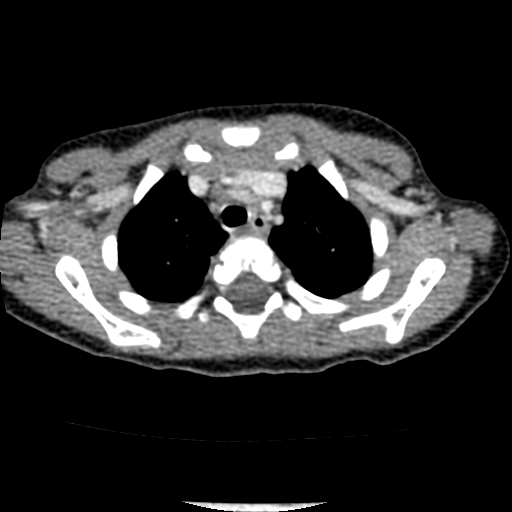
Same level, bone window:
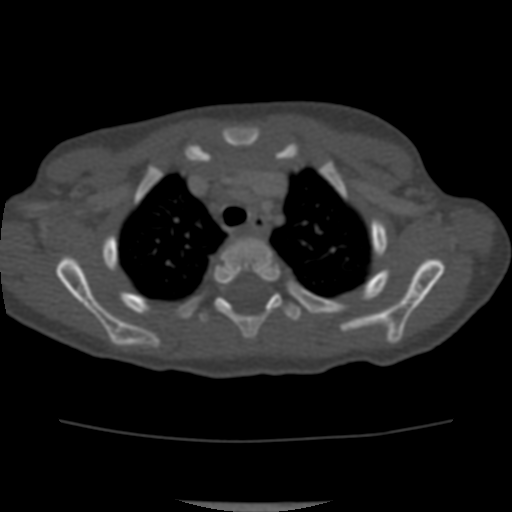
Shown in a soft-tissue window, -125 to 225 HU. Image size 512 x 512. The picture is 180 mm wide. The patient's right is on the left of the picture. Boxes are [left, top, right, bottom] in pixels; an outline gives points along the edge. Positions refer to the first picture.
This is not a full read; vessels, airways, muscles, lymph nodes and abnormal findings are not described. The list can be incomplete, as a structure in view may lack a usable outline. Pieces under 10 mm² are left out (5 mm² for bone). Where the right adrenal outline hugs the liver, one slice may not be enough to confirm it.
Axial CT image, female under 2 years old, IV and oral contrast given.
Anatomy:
The vertebral canal is at [229, 276, 267, 309]. Right lung: outline 173,173 185,181 189,192 204,205 226,235 207,257 201,281 190,294 174,300 152,299 134,286 120,264 120,231 127,217 146,195 165,176. The left lung is at outline 305,168 313,169 358,214 369,241 369,265 363,282 331,297 305,287 270,242 273,230 286,222 284,202 290,176. The thymus is at [218, 151, 272, 168]. Esophagus at [252, 216, 265, 229]. Bone: outline 66,256 77,261 85,274 92,295 103,308 122,321 154,333 159,339 159,344 157,346 148,344 118,345 112,342 101,322 70,293 56,275 56,265; [102, 236, 116, 269]; [120, 292, 148, 313]; [134, 165, 162, 202]; [181, 298, 197, 317]; [184, 144, 210, 161]; [214, 238, 280, 284]; outline 275,293 280,295 281,303 280,305 272,308 269,311 265,319 259,326 257,333 253,337 244,337 239,327 230,318 218,311 214,305 215,299 221,297 231,305 232,311 237,315 260,316 266,312 265,305; [223, 128, 257, 146]; [275, 143, 297, 159]; [284, 303, 301, 320]; outline 290,281 294,282 301,288 315,296 335,301 342,304 343,307 338,311 331,313 310,313 288,291 287,284; [319, 161, 347, 197]; outline 432,258 441,260 445,267 444,272 423,300 411,312 405,322 403,333 397,341 390,342 386,339 388,329 383,323 364,325 344,331 340,328 340,324 344,322 379,312 397,303 406,292 417,267 425,260; [363, 269, 388, 299]; [370, 220, 387, 255]. The body surface (skin) is at outline 288,101 345,106 384,121 407,139 442,188 482,205 510,230 510,273 485,302 441,342 410,357 386,363 350,363 309,373 217,377 145,367 94,355 28,326 1,306 4,300 0,272 1,207 32,180 57,147 98,130 195,108.